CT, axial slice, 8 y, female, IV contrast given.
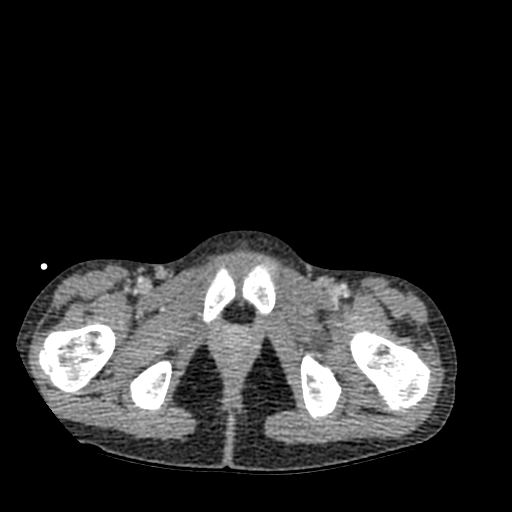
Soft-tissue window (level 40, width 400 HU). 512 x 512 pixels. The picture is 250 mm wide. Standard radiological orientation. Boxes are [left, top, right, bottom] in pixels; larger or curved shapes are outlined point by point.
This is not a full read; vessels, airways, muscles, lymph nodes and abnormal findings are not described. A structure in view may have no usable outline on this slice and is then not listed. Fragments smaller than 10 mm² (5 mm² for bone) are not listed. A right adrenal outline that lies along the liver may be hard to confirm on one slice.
On this slice:
Upper right femur at outline 94,324 103,324 114,333 114,346 110,357 101,369 79,389 67,391 58,387 48,378 42,365 41,348 44,340 53,332 77,330. Upper left femur: outline 357,331 380,336 415,352 424,360 430,370 430,380 421,400 405,409 397,409 387,402 352,354 351,341. Remaining bones: outline 164,361 170,364 171,373 168,387 162,403 155,409 143,408 136,405 131,396 131,383 148,368; outline 222,269 226,271 233,282 234,296 221,308 215,317 207,321 204,319 205,298 218,273; outline 258,266 265,269 273,288 274,304 268,312 262,312 253,302 243,295 242,289 244,286 244,281 249,276 249,274; outline 306,356 309,356 322,367 327,368 340,388 340,393 333,409 323,416 313,417 305,406 301,386 300,368 302,360. Body surface (skin) at outline 235,230 259,231 274,236 318,266 390,274 424,291 447,324 456,357 453,405 440,429 419,445 399,453 332,469 291,474 153,467 118,459 76,437 46,402 20,353 20,328 38,294 59,273 81,262 103,258 168,261 212,236.